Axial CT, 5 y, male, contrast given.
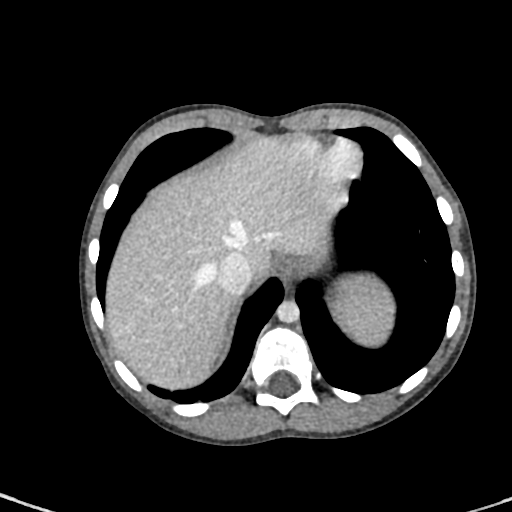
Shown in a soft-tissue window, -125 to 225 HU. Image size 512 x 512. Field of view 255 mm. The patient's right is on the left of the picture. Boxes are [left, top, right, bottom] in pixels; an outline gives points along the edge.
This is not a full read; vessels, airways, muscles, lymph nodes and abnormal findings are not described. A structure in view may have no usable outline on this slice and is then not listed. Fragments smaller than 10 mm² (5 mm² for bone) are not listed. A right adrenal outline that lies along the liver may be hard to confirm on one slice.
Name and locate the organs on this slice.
| Label | Position |
|---|---|
| Spinal canal | [269, 371, 296, 396] |
| Right lung | outline 198,128 219,130 227,133 229,138 145,192 119,234 105,275 101,299 96,286 100,236 106,215 126,175 136,159 163,136; outline 271,278 279,281 283,296 259,330 247,366 237,384 228,393 208,401 196,399 190,403 181,403 171,397 160,396 153,391 152,388 155,387 171,394 191,390 209,380 221,368 230,353 244,304; about 22.1 cm² on this slice |
| Left lung | outline 351,128 371,128 381,133 417,169 445,227 453,273 453,300 441,340 433,354 396,385 372,393 349,391 326,379 304,333 296,300 297,292 304,283 313,283 332,324 357,348 381,350 396,332 400,304 394,288 374,267 349,262 340,247 342,215 350,205 354,185 364,184 364,148 357,139 340,133; about 52.0 cm² on this slice |
| Heart | outline 286,133 338,136 357,144 362,154 362,167 360,172 350,180 346,202 332,201 308,174 280,151 274,140; about 9.3 cm² on this slice |
| Esophagus | [278, 257, 299, 279] |
| Liver | outline 268,138 289,163 311,179 333,204 340,206 327,224 326,250 322,254 299,255 274,248 270,256 271,274 260,280 254,278 250,261 244,254 230,251 221,261 217,281 236,301 225,324 212,369 202,380 185,388 150,383 125,363 108,328 108,281 124,232 154,188 209,166 248,144; about 78.4 cm² on this slice |
| Spleen | outline 345,272 371,272 384,283 391,294 395,304 395,317 389,336 378,346 369,347 354,341 331,317 325,297 326,290 334,278; about 10.1 cm² on this slice |
| Skeleton | [88, 239, 98, 263]; [91, 298, 103, 327]; [103, 184, 117, 208]; [115, 361, 140, 390]; [174, 403, 208, 416]; outline 276,328 287,329 303,340 308,360 311,363 310,385 316,397 315,402 298,402 285,414 272,405 260,405 256,398 258,394 269,394 281,399 288,398 301,389 302,385 298,377 287,369 279,368 258,384 252,372 252,363 260,340 265,334; [334, 389, 359, 402]; [393, 134, 421, 165]; [400, 368, 426, 392]; [437, 197, 453, 223]; [447, 306, 460, 336]; [452, 251, 463, 275] |
| Outer skin contour | outline 323,103 368,106 397,119 420,141 455,192 467,220 475,262 475,303 465,344 448,373 420,402 395,419 363,433 330,439 291,437 248,445 215,445 176,435 154,423 116,391 86,332 81,307 80,250 96,193 131,136 147,121 172,108 219,104 272,115 |